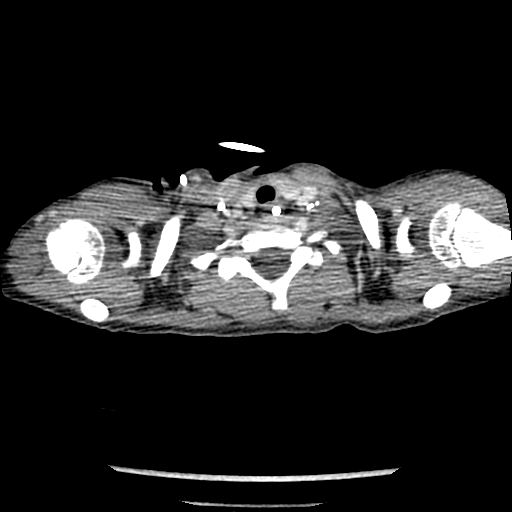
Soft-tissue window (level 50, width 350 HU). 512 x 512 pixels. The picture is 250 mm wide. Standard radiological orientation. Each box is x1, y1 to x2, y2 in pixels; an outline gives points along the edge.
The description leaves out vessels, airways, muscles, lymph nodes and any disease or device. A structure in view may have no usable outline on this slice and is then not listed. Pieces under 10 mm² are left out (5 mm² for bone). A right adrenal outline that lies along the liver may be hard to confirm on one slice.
Axial CT, boy aged 6, with intravenous and oral contrast.
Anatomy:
The vertebral canal is at x1=250 y1=248 x2=289 y2=282. Esophagus: x1=270 y1=203 x2=284 y2=216. Bone: outline [74, 219, 87, 222, 97, 230, 101, 237, 103, 263, 95, 276, 81, 283, 70, 281, 66, 273, 54, 266, 46, 243, 51, 232, 60, 230, 62, 223]; x1=81 y1=299 x2=108 y2=321; x1=125 y1=232 x2=140 y2=265; outline [172, 219, 175, 219, 178, 222, 177, 240, 171, 255, 167, 263, 161, 270, 160, 274, 152, 275, 152, 264, 156, 256, 162, 230, 166, 223]; x1=192 y1=253 x2=215 y2=270; x1=216 y1=240 x2=233 y2=250; outline [302, 246, 311, 249, 313, 252, 319, 252, 322, 261, 319, 265, 314, 265, 308, 260, 294, 274, 286, 290, 285, 309, 275, 309, 273, 307, 276, 300, 275, 293, 273, 291, 259, 288, 260, 286, 258, 284, 251, 278, 242, 275, 239, 270, 227, 280, 219, 275, 217, 271, 219, 262, 223, 257, 242, 257, 260, 277, 271, 284, 282, 277, 289, 269, 292, 263, 291, 254, 297, 248]; x1=241 y1=229 x2=301 y2=251; x1=308 y1=230 x2=325 y2=241; x1=325 y1=241 x2=339 y2=254; outline [360, 201, 365, 202, 374, 211, 376, 215, 379, 240, 379, 244, 376, 247, 370, 243, 359, 221, 358, 213, 356, 210, 358, 207, 357, 204]; x1=396 y1=218 x2=412 y2=252; x1=423 y1=283 x2=450 y2=308; outline [454, 203, 459, 206, 460, 211, 464, 208, 473, 210, 489, 222, 508, 230, 510, 255, 478, 266, 468, 266, 462, 261, 451, 268, 441, 263, 442, 260, 433, 253, 428, 231, 435, 214, 447, 204]. Body surface (skin) at outline [303, 162, 317, 164, 369, 185, 390, 182, 432, 168, 461, 170, 488, 182, 510, 207, 510, 292, 423, 325, 398, 331, 372, 333, 339, 327, 319, 333, 271, 333, 245, 337, 108, 331, 53, 315, 1, 293, 1, 248, 39, 210, 99, 180, 125, 176, 164, 183, 192, 170, 218, 175, 245, 170, 267, 174]; x1=228 y1=112 x2=256 y2=143.